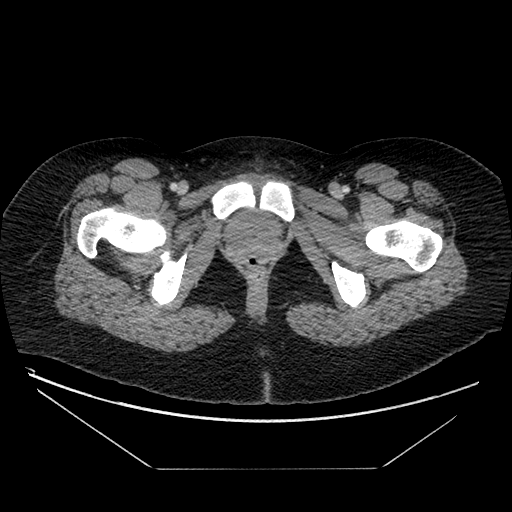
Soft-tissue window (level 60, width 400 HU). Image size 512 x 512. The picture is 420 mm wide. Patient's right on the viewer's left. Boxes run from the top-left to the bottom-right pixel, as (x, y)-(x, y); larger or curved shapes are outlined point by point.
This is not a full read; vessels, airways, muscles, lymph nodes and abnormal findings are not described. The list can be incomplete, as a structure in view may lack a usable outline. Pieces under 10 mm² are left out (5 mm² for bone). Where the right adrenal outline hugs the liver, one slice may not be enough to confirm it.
CT, axial slice, female, 13 years old, IV and oral contrast given.
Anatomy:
Upper right femur at outline (103, 209) (130, 214) (143, 220) (154, 220) (163, 229) (163, 240) (149, 249) (133, 251) (119, 247) (101, 235) (95, 244) (96, 254) (93, 257) (86, 256) (78, 244) (79, 227) (86, 215); area 18.6 cm². Bladder at (223, 209)-(282, 245); area 11.7 cm². Uterus with cervix at (225, 242)-(280, 265); area 6.0 cm². Rectum at (245, 265)-(267, 313); area 5.4 cm². Upper left femur at (366, 221)-(441, 271); area 16.6 cm². Remaining bones at outline (166, 251) (169, 253) (168, 258) (166, 260) (167, 261) (176, 262) (184, 255) (186, 256) (186, 260) (181, 275) (182, 278) (175, 297) (167, 303) (159, 304) (152, 296) (151, 290) (154, 284) (154, 275) (163, 267) (165, 263) (162, 260) (161, 256); (213, 182)-(255, 219); (260, 182)-(294, 221); (331, 262)-(366, 306). The body surface (skin) is at outline (122, 136) (149, 140) (170, 152) (234, 136) (282, 138) (330, 153) (343, 152) (372, 140) (404, 136) (428, 138) (453, 146) (493, 172) (503, 193) (510, 221) (511, 272) (501, 323) (470, 347) (406, 381) (373, 393) (317, 405) (296, 403) (243, 407) (181, 401) (94, 377) (51, 359) (26, 355) (16, 343) (2, 296) (2, 216) (25, 180) (47, 159) (77, 144).